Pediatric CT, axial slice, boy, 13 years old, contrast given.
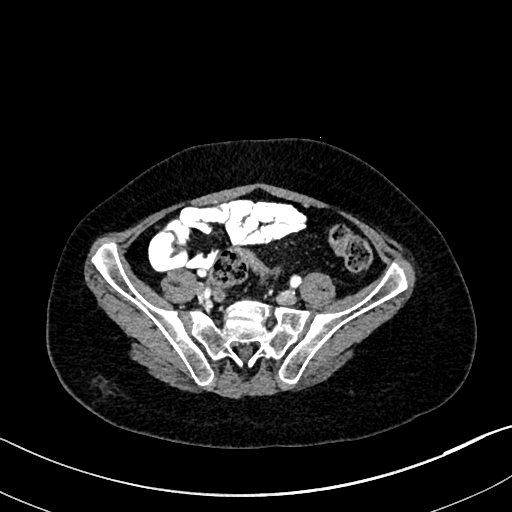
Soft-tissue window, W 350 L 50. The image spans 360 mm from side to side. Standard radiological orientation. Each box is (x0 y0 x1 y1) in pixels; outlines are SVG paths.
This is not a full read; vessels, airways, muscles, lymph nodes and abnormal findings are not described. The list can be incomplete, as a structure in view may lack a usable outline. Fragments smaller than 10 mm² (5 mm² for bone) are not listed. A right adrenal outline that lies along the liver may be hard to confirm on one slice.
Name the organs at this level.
Small intestine, large intestine and rectum.
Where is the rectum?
At (212 287 225 302).
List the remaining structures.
Small intestine: outline M239 200L291 205L306 217V226L268 243L228 245L231 242L225 226L221 222L210 221L212 229L209 233L191 228L187 246L190 258L199 252L205 257L212 248H221L207 269L180 266L159 272L153 268L148 258L149 243L170 220L180 217L183 208H207Z
Large intestine: outline M231 246L250 249L268 268H279L280 271L278 275L268 284L263 286L259 276L248 266L247 276L241 283L233 284L228 288L213 284L209 279L210 267L218 254L225 248Z; outline M338 223H343L358 236L365 239L369 244L372 252V259L366 269L358 272L349 270L344 263V257L342 255H337L333 251L327 237L329 230Z
Bones: outline M110 243L115 245L124 273L135 290L153 306L177 313L188 337L202 353L209 366L212 378L208 383L201 385L196 381L180 355L154 321L140 307L115 289L96 267L92 258L104 244Z; outline M243 301L258 302L267 306V316L260 323L268 333L278 324L275 314L277 308L284 307L309 313L296 339L278 358L262 355L249 365L248 362L259 350L260 343L257 340H233L229 347L241 361V365L229 354L214 359L204 344L192 333L194 323L190 313L201 312L218 330H222L229 319V308Z; outline M394 263L403 271L407 283L406 288L343 323L308 360L294 383L281 379L280 370L285 360L306 336L314 318L318 314L342 312L362 301L376 288Z
Skin surface: outline M276 138L316 140L356 156L393 183L439 230L461 272L475 316V352L462 384L438 408L398 429L360 441L309 447L220 449L183 445L121 429L89 411L59 382L46 348L48 298L58 260L72 231L97 205L177 152L214 142Z